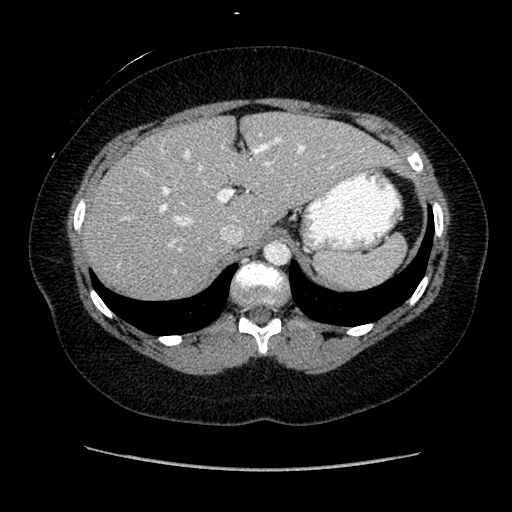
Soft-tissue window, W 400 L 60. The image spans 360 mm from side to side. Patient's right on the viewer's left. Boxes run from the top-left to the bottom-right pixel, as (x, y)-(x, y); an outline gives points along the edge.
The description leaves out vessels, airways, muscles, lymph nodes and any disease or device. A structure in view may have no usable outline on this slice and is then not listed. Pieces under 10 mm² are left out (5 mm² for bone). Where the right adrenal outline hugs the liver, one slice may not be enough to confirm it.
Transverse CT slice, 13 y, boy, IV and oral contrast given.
Anatomy:
Spinal canal at (249, 306)-(270, 322). Right lung at outline (232, 265) (235, 266) (235, 270) (229, 280) (227, 296) (220, 311) (202, 327) (184, 333) (157, 335) (137, 327) (115, 313) (98, 294) (93, 283) (95, 278) (104, 288) (131, 300) (173, 302) (201, 294). Left lung: outline (429, 218) (432, 219) (433, 234) (423, 276) (408, 297) (377, 319) (358, 325) (319, 321) (304, 312) (294, 299) (290, 285) (290, 266) (294, 262) (309, 282) (337, 294) (365, 292) (395, 278) (418, 255). Liver at outline (268, 111) (349, 124) (394, 151) (409, 168) (415, 182) (385, 167) (371, 166) (353, 171) (305, 203) (288, 209) (257, 241) (223, 254) (200, 279) (177, 295) (142, 298) (109, 284) (88, 257) (84, 230) (96, 189) (111, 167) (131, 148) (154, 134) (218, 116) (233, 116) (233, 146) (238, 153) (246, 152) (249, 148) (240, 130) (240, 120). The spleen is at outline (395, 232) (399, 233) (405, 240) (405, 255) (396, 269) (385, 280) (376, 285) (362, 289) (341, 287) (322, 276) (312, 264) (314, 255) (321, 251) (365, 254) (378, 248). The stomach is at outline (367, 168) (382, 172) (403, 200) (403, 210) (395, 225) (369, 249) (343, 251) (326, 247) (316, 250) (308, 248) (301, 239) (299, 229) (306, 206) (336, 182). Bones: (73, 201)-(85, 229); outline (92, 291) (100, 298) (111, 313) (111, 316) (108, 316) (103, 313) (96, 306) (91, 297); (159, 336)-(181, 345); (236, 263)-(283, 295); outline (241, 318) (245, 318) (260, 328) (267, 326) (274, 319) (278, 319) (280, 321) (281, 329) (276, 334) (272, 334) (268, 338) (267, 349) (265, 352) (263, 353) (259, 350) (256, 339) (250, 333) (242, 331) (241, 332) (239, 330) (238, 326); (347, 324)-(372, 336); (408, 152)-(422, 171); (410, 278)-(427, 303); (433, 203)-(443, 235). Skin surface: outline (240, 46) (306, 48) (356, 62) (389, 79) (411, 97) (460, 153) (475, 180) (485, 209) (488, 239) (477, 298) (467, 328) (454, 349) (431, 373) (397, 397) (326, 423) (306, 427) (266, 422) (233, 427) (198, 427) (148, 419) (121, 407) (92, 386) (66, 355) (30, 268) (30, 224) (40, 188) (54, 157) (90, 112) (125, 83) (162, 64) (199, 52).